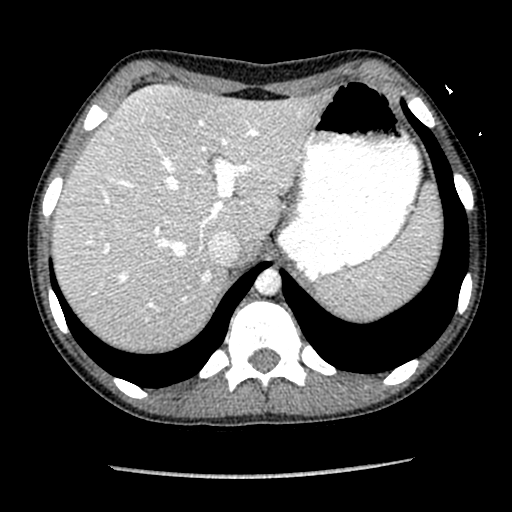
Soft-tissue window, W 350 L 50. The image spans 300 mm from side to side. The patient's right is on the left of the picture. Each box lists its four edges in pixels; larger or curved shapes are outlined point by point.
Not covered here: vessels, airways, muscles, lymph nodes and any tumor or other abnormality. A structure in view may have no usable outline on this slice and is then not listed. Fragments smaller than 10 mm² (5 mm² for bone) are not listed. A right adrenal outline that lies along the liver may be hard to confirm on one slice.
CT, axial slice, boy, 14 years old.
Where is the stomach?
Outline (349, 79) (369, 80) (392, 99) (419, 150) (421, 180) (402, 229) (385, 248) (365, 261) (311, 280) (298, 270) (275, 238) (294, 201) (302, 158) (316, 121) (338, 85).
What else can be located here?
- Spinal canal: left=247, top=347, right=280, bottom=373
- Right lung: outline (261, 264) (265, 266) (234, 307) (223, 339) (207, 360) (189, 377) (159, 387) (138, 385) (112, 374) (98, 364) (70, 330) (56, 291) (81, 324) (105, 345) (127, 354) (152, 356) (173, 352) (197, 337) (212, 319) (226, 293) (242, 276)
- Left lung: outline (406, 110) (433, 135) (449, 165) (453, 187) (467, 224) (467, 268) (459, 285) (453, 313) (427, 348) (388, 369) (350, 371) (328, 362) (308, 340) (284, 295) (282, 274) (289, 276) (328, 314) (357, 326) (383, 320) (401, 310) (426, 288) (442, 257) (446, 223) (432, 158)
- Liver: outline (158, 84) (183, 86) (244, 101) (280, 100) (312, 94) (330, 86) (331, 89) (311, 122) (293, 182) (281, 194) (279, 218) (255, 257) (227, 278) (201, 328) (191, 339) (166, 351) (140, 353) (105, 342) (72, 309) (56, 276) (53, 230) (66, 179) (91, 136) (130, 95)
- Spleen: outline (429, 180) (433, 181) (437, 192) (442, 238) (435, 265) (425, 283) (409, 300) (374, 321) (352, 321) (328, 310) (318, 299) (315, 284) (362, 266) (387, 251) (407, 227) (422, 188)
- Bones: left=43, top=178, right=62, bottom=215; outline (50, 290) (55, 295) (63, 314) (66, 326) (65, 331) (62, 331) (58, 327) (52, 314) (49, 303); outline (94, 105) (96, 105) (102, 111) (104, 111) (107, 114) (107, 116) (95, 127) (89, 130) (86, 129) (84, 121) (90, 109); outline (116, 378) (137, 386) (146, 395) (141, 398) (136, 398) (126, 394) (116, 385) (114, 381); outline (218, 350) (221, 350) (225, 354) (228, 359) (228, 364) (210, 376) (201, 377) (201, 370) (211, 356); outline (257, 301) (279, 306) (291, 319) (301, 344) (296, 361) (305, 373) (302, 385) (283, 376) (272, 376) (265, 384) (258, 377) (247, 377) (230, 390) (226, 373) (232, 362) (226, 338) (230, 337) (232, 320) (238, 312) with a hole (261, 346) (270, 347) (281, 357) (278, 364) (265, 374) (254, 369) (247, 361) (247, 357); outline (306, 346) (310, 346) (316, 354) (323, 361) (333, 367) (335, 371) (332, 374) (326, 375) (308, 366) (302, 359) (302, 352); outline (413, 360) (417, 361) (417, 365) (412, 374) (406, 379) (396, 384) (387, 384) (384, 382) (384, 380) (396, 368); outline (414, 98) (419, 98) (431, 114) (434, 123) (432, 126) (429, 126) (420, 120) (409, 107) (408, 104); left=455, top=174, right=472, bottom=208; left=458, top=274, right=471, bottom=312
- Skin surface: outline (148, 49) (251, 62) (294, 60) (348, 49) (373, 50) (401, 65) (430, 96) (461, 144) (479, 181) (485, 207) (486, 259) (481, 297) (471, 324) (452, 355) (425, 384) (389, 407) (347, 419) (240, 427) (169, 425) (146, 421) (119, 409) (96, 393) (67, 364) (50, 339) (34, 298) (27, 251) (30, 205) (50, 155) (83, 102) (118, 61)